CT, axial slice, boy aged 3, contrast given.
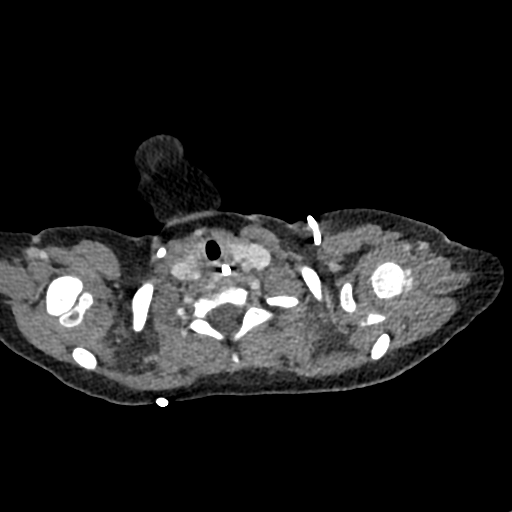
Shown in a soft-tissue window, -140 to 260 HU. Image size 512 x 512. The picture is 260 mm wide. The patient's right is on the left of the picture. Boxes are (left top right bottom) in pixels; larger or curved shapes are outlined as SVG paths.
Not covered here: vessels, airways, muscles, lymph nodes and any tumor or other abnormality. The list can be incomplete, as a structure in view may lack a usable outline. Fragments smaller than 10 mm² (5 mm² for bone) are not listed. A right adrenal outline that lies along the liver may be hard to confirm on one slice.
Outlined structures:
Spinal canal at (206 304 242 333). The esophagus is at (210 262 241 279). Bones: (46 276 92 326); (72 347 96 368); (132 284 152 330); outline M230 288H240L244 290L246 292L245 301L242 304H236L228 301L220 303L212 307L201 318L211 328L218 332L222 336L221 338L219 339L207 334H202L194 330L190 325L199 318L195 315L194 304L201 299L213 300L219 294Z; outline M251 307L262 309L269 313L270 315L265 320L253 326L239 337H236V334L242 326L243 318L246 312Z; (267 296 297 307); (301 267 321 299); (340 283 355 312); (367 314 384 324); (371 262 411 297); (371 334 389 359). The skin surface is at outline M159 136L172 139L208 178L221 200L233 210L294 220L332 210L369 208L412 218L454 240L492 254L503 270L501 288L476 318L438 350L403 373L374 385L322 393L211 396L154 405L118 404L83 393L1 345V230L29 232L75 225L101 226L133 234L149 230L154 224V215L140 188L138 155L147 141Z.